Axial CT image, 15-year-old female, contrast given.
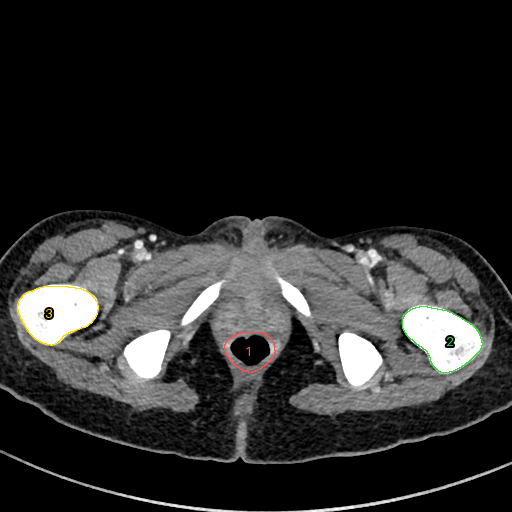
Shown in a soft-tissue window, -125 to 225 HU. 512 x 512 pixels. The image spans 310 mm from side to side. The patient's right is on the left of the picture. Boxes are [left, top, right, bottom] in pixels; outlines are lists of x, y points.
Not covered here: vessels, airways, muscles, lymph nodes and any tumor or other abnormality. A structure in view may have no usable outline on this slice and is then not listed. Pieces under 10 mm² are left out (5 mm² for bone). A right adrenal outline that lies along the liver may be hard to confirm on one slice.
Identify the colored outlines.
1: rectum
2: left proximal femur
3: right proximal femur
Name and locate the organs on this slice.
- Rectum: [224, 332, 275, 372]
- Right proximal femur: outline 43,286 68,286 86,290 97,301 98,309 95,318 87,326 67,333 55,344 50,345 38,341 26,329 18,313 17,305 23,294
- Left proximal femur: outline 419,306 447,310 472,324 481,338 480,350 461,367 449,372 438,371 432,365 427,352 410,339 402,328 404,314
- Other bones: [124, 330, 169, 378]; outline 219,282 220,284 217,297 194,319 186,324 183,324 182,320 185,314 200,294 208,287; outline 279,278 292,285 300,292 306,301 309,315 306,315 299,311 286,299 282,293 282,287 278,279; [338, 333, 381, 386]
- Skin surface: outline 72,210 122,212 181,233 197,232 228,216 278,216 327,236 386,226 413,226 451,234 475,249 510,288 510,408 461,431 386,451 282,465 187,459 120,445 72,429 0,388 1,254 38,222